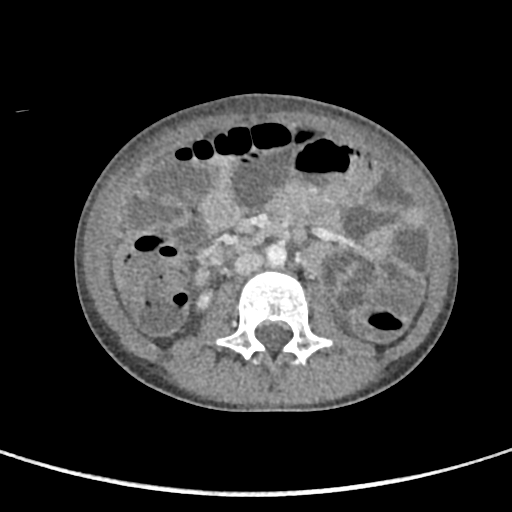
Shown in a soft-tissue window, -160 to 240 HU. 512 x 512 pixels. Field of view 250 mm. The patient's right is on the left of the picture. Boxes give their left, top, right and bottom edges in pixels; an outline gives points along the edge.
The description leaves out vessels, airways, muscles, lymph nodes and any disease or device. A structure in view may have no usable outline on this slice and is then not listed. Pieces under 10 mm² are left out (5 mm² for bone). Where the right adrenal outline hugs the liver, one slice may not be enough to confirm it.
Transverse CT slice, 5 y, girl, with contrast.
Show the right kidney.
At left=196, top=288, right=214, bottom=311.
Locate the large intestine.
Outline (143, 232) (159, 232) (174, 238) (189, 275) (187, 320) (179, 330) (167, 336) (148, 335) (135, 324) (120, 300) (114, 281) (112, 264) (116, 250) (126, 238); outline (267, 120) (294, 127) (312, 128) (318, 133) (312, 139) (299, 145) (286, 145) (269, 150) (256, 149) (242, 156) (218, 154) (208, 160) (192, 158) (187, 162) (179, 162) (174, 159) (175, 149) (187, 146) (196, 139) (209, 138) (233, 126) (250, 125); left=350, top=305, right=408, bottom=343.
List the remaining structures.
Small intestine: outline (324, 133) (351, 142) (382, 161) (408, 184) (423, 206) (429, 230) (427, 284) (423, 300) (411, 318) (376, 303) (355, 305) (346, 319) (334, 313) (329, 293) (304, 266) (302, 253) (307, 245) (317, 241) (349, 247) (354, 243) (322, 227) (308, 225) (307, 240) (296, 245) (274, 234) (267, 213) (255, 213) (241, 218) (192, 258) (185, 255) (178, 240) (167, 232) (144, 230) (122, 237) (118, 232) (117, 210) (124, 191) (143, 164) (160, 152) (169, 150) (178, 164) (193, 160) (205, 163) (217, 156) (242, 158) (256, 151) (300, 147)
Bones: outline (265, 272) (285, 274) (298, 282) (307, 306) (307, 324) (310, 331) (319, 338) (331, 341) (330, 345) (313, 351) (304, 363) (296, 363) (298, 357) (293, 352) (284, 351) (294, 333) (291, 326) (280, 319) (266, 318) (254, 328) (253, 334) (264, 349) (254, 351) (248, 359) (240, 352) (216, 342) (237, 331) (240, 321) (238, 306) (243, 289) (252, 278)
Skin surface: outline (250, 93) (288, 94) (320, 100) (376, 122) (399, 138) (423, 162) (441, 189) (451, 212) (457, 239) (458, 271) (455, 298) (445, 327) (430, 351) (407, 375) (361, 401) (315, 411) (242, 412) (194, 405) (153, 389) (123, 369) (100, 344) (82, 310) (74, 270) (76, 232) (86, 199) (109, 161) (132, 137) (169, 114) (210, 100)